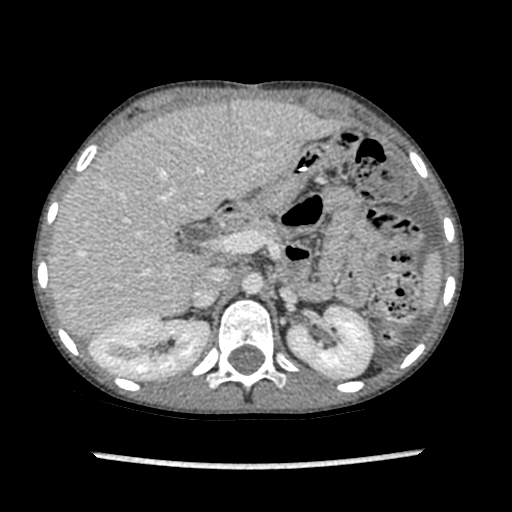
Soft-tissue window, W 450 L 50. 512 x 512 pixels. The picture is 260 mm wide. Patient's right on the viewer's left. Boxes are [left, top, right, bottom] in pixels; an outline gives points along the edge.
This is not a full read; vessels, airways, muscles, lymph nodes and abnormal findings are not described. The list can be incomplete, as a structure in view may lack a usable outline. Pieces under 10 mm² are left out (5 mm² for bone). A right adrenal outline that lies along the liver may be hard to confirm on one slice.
Pediatric CT, axial slice, female aged 9, with intravenous and oral contrast.
Anatomy:
Spinal canal: outline 245,344 257,347 261,351 263,356 260,366 251,373 243,373 238,371 229,360 230,353 234,349
Liver: outline 242,99 296,104 320,118 342,121 346,125 305,140 281,172 247,191 223,199 208,215 178,229 173,239 176,249 211,259 211,263 195,276 191,302 185,310 175,314 138,312 124,315 100,327 87,339 71,334 56,311 50,264 58,214 74,184 112,145 149,120 177,110
Spleen: outline 432,252 439,252 440,254 442,262 442,275 433,308 429,312 424,313 422,310 424,269 426,259 428,255
Stomach: outline 314,142 318,142 331,150 331,160 317,168 282,207 271,212 262,211 253,199 265,187 279,178 306,146
Pancreas: outline 262,219 269,219 272,221 280,238 279,241 270,238 261,231 256,229 244,229 233,231 227,229 232,224 240,221
Duodenum: outline 249,200 252,201 260,212 260,217 249,219 231,219 218,235 209,239 197,242 187,242 182,238 181,232 186,226 208,220 219,209 227,204 246,202
Small intestine: outline 338,183 349,184 365,204 416,222 422,232 417,242 393,245 387,249 386,271 372,281 363,307 334,295 315,301 302,299 292,285 300,281 292,275 282,254 283,236 277,223 278,214 304,194 319,192 with a hole 310,232 322,233 323,241 318,280 307,283 312,253 302,237
Large intestine: outline 347,129 361,130 374,136 389,146 408,165 419,181 419,189 409,202 402,205 372,204 361,199 351,179 342,182 327,182 323,179 321,171 335,160 334,148 328,142 335,134; outline 418,243 417,265 421,281 418,317 406,325 393,324 375,317 367,308 368,299 376,280 389,271 386,263 390,249; outline 385,326 394,328 400,335 399,345 392,350 383,349 376,342 375,338 377,331
Right kidney: outline 137,315 159,315 164,320 203,320 209,325 207,343 189,368 172,377 139,380 110,373 94,361 88,344 105,328
Left kidney: outline 334,304 344,306 358,314 366,322 373,343 373,353 365,369 360,374 347,379 338,379 321,373 297,356 287,341 291,327 303,322 316,341 321,340 327,348 336,346 321,314 327,306
Bones: [38, 262, 48, 287]; [47, 202, 58, 222]; [59, 329, 77, 355]; [76, 145, 96, 171]; [115, 378, 139, 390]; outline 243,300 257,303 269,317 273,343 272,365 277,372 285,376 285,381 280,387 265,376 248,386 241,381 228,379 211,387 207,378 219,371 218,358 203,373 197,375 193,373 213,348 219,355 221,353 219,331 224,314 231,305 with a hole 243,343 256,345 265,355 265,361 260,368 250,375 238,373 227,361 230,351; [278, 354, 297, 371]; [337, 382, 363, 392]; [401, 344, 424, 367]; [410, 152, 427, 177]; [443, 218, 454, 241]; [443, 276, 455, 304]
Skin surface: outline 188,80 247,83 308,80 341,86 383,110 408,133 428,158 449,193 460,221 463,276 455,309 443,336 426,361 402,383 368,401 315,413 179,413 136,405 104,393 83,378 60,353 40,315 32,282 34,240 44,202 73,154 111,111 138,92